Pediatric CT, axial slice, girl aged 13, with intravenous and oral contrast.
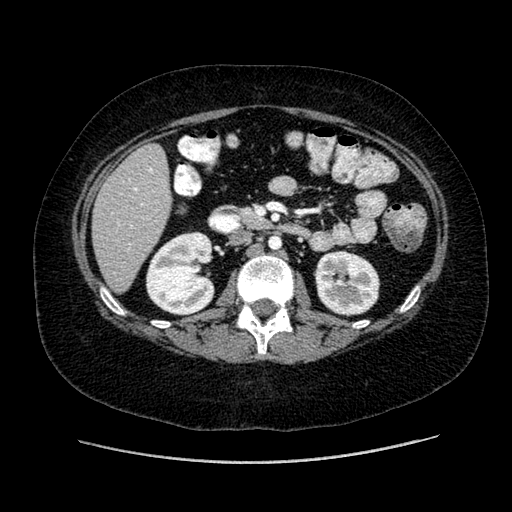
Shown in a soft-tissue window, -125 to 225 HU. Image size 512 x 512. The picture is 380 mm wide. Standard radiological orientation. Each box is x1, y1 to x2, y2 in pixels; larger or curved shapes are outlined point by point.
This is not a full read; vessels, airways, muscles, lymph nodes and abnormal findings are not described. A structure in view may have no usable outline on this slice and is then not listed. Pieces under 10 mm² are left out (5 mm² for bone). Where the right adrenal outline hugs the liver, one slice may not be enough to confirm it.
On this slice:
[{"structure": "liver", "location": ["outline [151, 141, 158, 142, 166, 156, 171, 208, 159, 240, 128, 290, 120, 294, 106, 283, 98, 266, 92, 239, 92, 211, 100, 188, 111, 172, 133, 151]"]},
{"structure": "right kidney", "location": ["outline [191, 232, 203, 234, 210, 242, 211, 257, 206, 262, 198, 262, 200, 266, 197, 273, 212, 283, 213, 295, 208, 303, 197, 311, 185, 314, 172, 313, 157, 305, 150, 297, 146, 287, 147, 271, 152, 258, 162, 246, 177, 236]"]},
{"structure": "large intestine", "location": ["x1=173 y1=160 x2=201 y2=196", "x1=177 y1=127 x2=220 y2=173", "x1=225 y1=132 x2=240 y2=148", "outline [322, 124, 332, 126, 339, 135, 346, 132, 353, 134, 359, 138, 363, 147, 391, 157, 399, 168, 398, 177, 363, 188, 337, 181, 329, 173, 320, 176, 313, 172, 308, 166, 311, 154, 302, 149, 293, 150, 284, 141, 284, 134, 290, 129, 304, 132]", "x1=382 y1=202 x2=426 y2=252"]},
{"structure": "duodenum", "location": ["x1=208 y1=205 x2=241 y2=234", "outline [285, 222, 296, 224, 308, 229, 311, 233, 311, 236, 308, 239, 305, 239, 296, 234, 286, 233, 279, 230, 277, 227]"]},
{"structure": "small intestine", "location": ["x1=268 y1=175 x2=298 y2=197", "outline [373, 189, 385, 192, 388, 203, 375, 218, 377, 232, 371, 241, 365, 243, 334, 244, 330, 249, 325, 251, 314, 251, 310, 247, 309, 242, 315, 232, 325, 231, 336, 222, 346, 224, 351, 218, 356, 218, 359, 214, 355, 206, 356, 195]"]},
{"structure": "left kidney", "location": ["outline [332, 251, 344, 251, 361, 256, 377, 272, 379, 278, 378, 298, 366, 311, 356, 315, 343, 315, 332, 311, 321, 301, 313, 272, 321, 256]"]},
{"structure": "skeleton", "location": ["outline [102, 288, 107, 290, 113, 300, 123, 310, 122, 314, 116, 313, 105, 303, 100, 295, 100, 290]", "x1=153 y1=321 x2=169 y2=327", "outline [263, 256, 279, 258, 290, 271, 292, 292, 284, 302, 283, 308, 286, 311, 291, 330, 284, 329, 274, 333, 265, 345, 265, 352, 260, 353, 254, 335, 238, 324, 240, 314, 247, 306, 263, 327, 275, 317, 282, 306, 266, 296, 250, 302, 246, 301, 239, 292, 238, 279, 244, 266, 254, 258]", "x1=353 y1=320 x2=368 y2=328", "outline [416, 286, 419, 286, 420, 289, 418, 297, 408, 308, 401, 310, 402, 306]"]},
{"structure": "outer skin contour", "location": ["outline [210, 64, 312, 66, 369, 78, 410, 102, 447, 143, 464, 169, 481, 210, 489, 283, 487, 315, 477, 349, 466, 367, 448, 384, 410, 405, 337, 427, 293, 432, 253, 429, 197, 431, 157, 423, 109, 407, 78, 391, 57, 371, 40, 338, 34, 293, 34, 231, 50, 180, 85, 125, 117, 95, 154, 76]"]}]